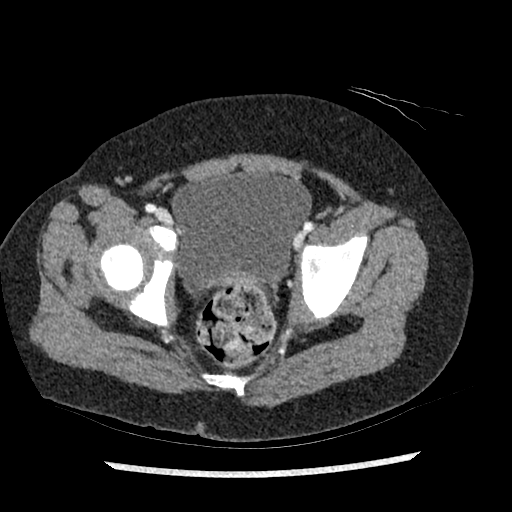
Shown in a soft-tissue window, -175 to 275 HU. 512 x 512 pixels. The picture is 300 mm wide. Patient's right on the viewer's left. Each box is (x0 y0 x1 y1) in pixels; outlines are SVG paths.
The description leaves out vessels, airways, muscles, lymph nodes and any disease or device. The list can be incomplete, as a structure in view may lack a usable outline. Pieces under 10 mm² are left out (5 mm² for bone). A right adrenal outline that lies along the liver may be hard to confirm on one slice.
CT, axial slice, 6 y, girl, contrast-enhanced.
Outlined structures:
The right femoral head is at (101 244 142 290). Urinary bladder: outline M239 171L287 176L303 183L311 194L309 214L291 240L287 271L277 281L247 271H228L189 293L182 284L176 264L181 234L171 208L172 195L187 182Z. The rectum is at outline M240 283L256 285L265 292L275 313L277 328L273 341L263 356L245 367L227 368L213 361L201 349L195 336V321L200 308L214 292Z. The uterus and cervix are at outline M228 273L250 274L266 281L268 285H264L255 281L241 280L233 281L214 289L204 291L210 284L218 278Z. Other bones at outline M155 260H169L172 264L164 291V306L167 320L165 325H158L144 319L136 315L129 308L131 301L144 290L145 285L151 279Z; (149 226 176 251); outline M205 374L221 376L230 375L240 379H245L246 381L243 385V393L239 395L233 387H221L214 383H209L204 377Z; outline M363 235L367 238L366 246L349 291L333 312L325 317L317 318L304 301L303 296L301 262L304 248L313 245L337 246L355 236Z. The skin surface is at outline M258 93L313 96L345 106L369 119L407 152L453 214L471 251L473 287L461 338L445 367L420 394L392 411L336 431L285 441H212L128 425L50 400L40 391L26 367L1 297V238L42 193L71 174L100 145L117 134L187 102Z.